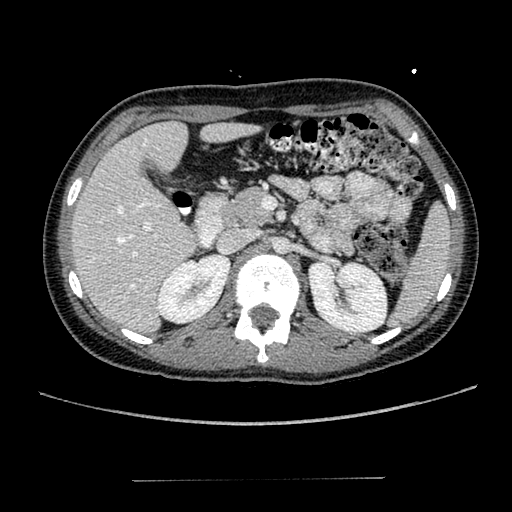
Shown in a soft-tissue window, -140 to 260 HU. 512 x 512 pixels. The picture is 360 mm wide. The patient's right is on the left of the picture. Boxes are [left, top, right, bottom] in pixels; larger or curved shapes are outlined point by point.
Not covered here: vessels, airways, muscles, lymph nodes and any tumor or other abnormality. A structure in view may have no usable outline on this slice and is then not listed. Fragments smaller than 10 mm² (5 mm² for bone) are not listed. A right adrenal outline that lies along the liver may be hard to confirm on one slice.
Axial CT image, 15 y, boy, with intravenous and oral contrast.
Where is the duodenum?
Outline 214,193 220,194 226,198 225,205 222,211 223,227 211,246 204,247 200,243 194,224 194,219 196,210 201,200 205,196.
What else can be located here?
Spinal canal: outline 259,305 267,305 276,310 276,318 271,324 261,325 255,323 252,320 250,316 250,311 254,307
Liver: outline 170,120 183,122 187,127 187,138 176,166 166,171 153,159 144,157 140,167 147,180 172,203 182,222 194,235 196,246 191,255 170,269 158,287 156,312 159,327 152,332 138,332 106,317 91,302 76,268 71,224 79,198 106,151 140,128; outline 222,122 250,124 259,126 260,128 245,135 222,142 205,141 200,137 200,131 204,126
Spleen: outline 436,200 441,202 445,208 449,221 450,243 445,272 435,293 418,315 405,323 391,326 388,322 420,243 426,218
Pancreas: outline 253,186 260,187 265,191 265,195 259,201 259,206 263,210 272,214 271,220 253,228 242,228 230,225 226,221 224,215 226,206 242,190
Small intestine: outline 352,171 362,172 387,184 411,201 411,210 407,221 401,224 377,217 362,220 349,231 353,248 350,255 326,253 309,245 292,219 298,207 297,200 265,179 271,174 302,180 321,176 344,178
Large intestine: outline 173,189 180,189 186,191 193,198 193,208 187,218 184,217 179,211 169,194 169,192; outline 352,112 363,112 379,121 421,160 424,180 417,195 402,193 392,181 356,167 333,173 314,170 310,166 312,154 309,151 296,146 276,151 265,141 266,132 277,121 296,124 308,118 327,120; outline 369,221 395,224 407,234 407,266 403,276 397,282 392,282 384,277 356,248 352,240 351,232
Right kidney: outline 210,254 225,256 230,261 225,284 214,305 201,316 188,322 176,323 164,318 158,308 158,295 166,277 182,262 200,259
Left kidney: outline 318,261 330,265 335,270 348,262 355,262 377,274 383,283 387,298 387,314 379,327 365,332 349,332 332,326 321,317 314,306 308,276 309,265
Bones: outline 77,179 80,180 81,186 75,200 69,205 67,202 68,193 73,183; outline 70,272 73,272 79,280 82,291 80,297 73,291 70,286; outline 124,328 149,338 151,342 138,343 131,340 122,332 122,329; outline 261,254 284,260 291,266 299,286 297,300 289,315 287,340 285,343 274,341 266,344 264,352 268,358 264,362 258,361 260,349 256,345 248,339 242,340 236,337 234,333 243,309 237,301 236,294 240,268 with a hole 262,303 267,303 280,315 273,327 263,334 256,327 257,323 247,315 250,308; outline 397,327 400,330 393,337 381,343 372,342 373,338; [409, 132, 417, 143]; outline 446,274 450,275 451,283 445,295 439,300 437,298 439,287; [445, 184, 455, 209]
Skin surface: outline 299,78 358,80 395,92 424,118 457,165 475,209 479,251 469,296 451,328 432,348 412,360 349,381 313,387 259,381 180,381 121,369 88,353 69,333 52,303 42,259 44,223 52,192 66,162 87,132 117,103 145,90 192,84 257,84